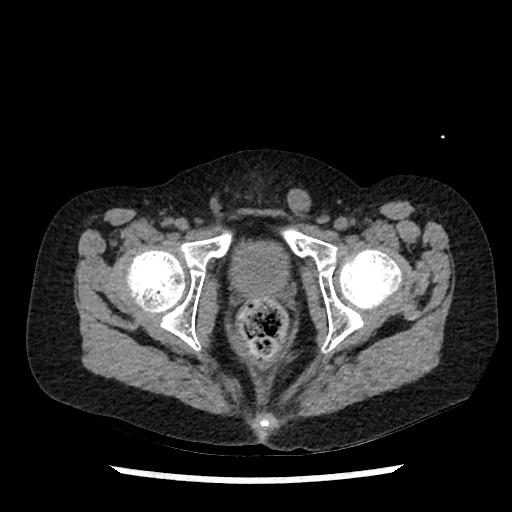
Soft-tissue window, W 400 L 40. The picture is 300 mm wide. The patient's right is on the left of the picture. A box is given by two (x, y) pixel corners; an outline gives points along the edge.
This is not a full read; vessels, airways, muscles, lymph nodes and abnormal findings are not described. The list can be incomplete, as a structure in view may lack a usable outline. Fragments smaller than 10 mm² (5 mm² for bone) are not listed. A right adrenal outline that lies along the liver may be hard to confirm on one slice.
CT, axial slice, male, 10 years old.
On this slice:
- Urinary bladder: outline (254, 239) (274, 240) (285, 249) (289, 260) (289, 275) (284, 288) (280, 291) (257, 295) (245, 294) (238, 291) (232, 283) (231, 265) (236, 246) (241, 242)
- Rectum: outline (260, 297) (277, 301) (284, 308) (288, 320) (287, 334) (283, 345) (273, 361) (263, 370) (259, 370) (253, 365) (241, 347) (235, 325) (236, 316) (241, 306) (250, 299)
- Gonad (testis): (288, 189)-(310, 212)
- Right femoral head: outline (154, 250) (166, 252) (176, 258) (184, 277) (184, 286) (178, 299) (168, 308) (155, 312) (140, 306) (132, 297) (127, 282) (128, 270) (133, 260) (140, 254)
- Left femoral head: outline (367, 250) (376, 250) (388, 256) (397, 265) (401, 275) (399, 284) (393, 293) (379, 304) (364, 308) (354, 304) (345, 296) (340, 286) (340, 273) (343, 267) (355, 256)
- Other bones: outline (224, 234) (230, 237) (227, 249) (222, 255) (209, 258) (203, 269) (204, 276) (193, 321) (197, 345) (193, 347) (161, 325) (164, 316) (184, 302) (192, 282) (190, 272) (193, 269) (197, 270) (199, 268) (196, 266) (192, 267) (187, 263) (182, 246) (190, 242) (207, 240); outline (289, 230) (330, 244) (336, 249) (332, 266) (332, 285) (335, 294) (344, 305) (355, 311) (362, 321) (360, 327) (349, 333) (334, 347) (329, 348) (329, 353) (327, 354) (323, 353) (322, 350) (327, 345) (326, 340) (330, 331) (330, 323) (327, 306) (318, 281) (319, 268) (311, 255) (301, 256) (292, 249) (284, 235)
- Outer skin contour: outline (253, 149) (303, 154) (361, 184) (403, 174) (431, 178) (453, 189) (468, 203) (483, 228) (493, 260) (497, 336) (481, 375) (463, 401) (413, 425) (351, 447) (326, 452) (277, 451) (256, 445) (204, 445) (172, 439) (70, 407) (41, 388) (28, 362) (26, 323) (38, 252) (57, 212) (71, 199) (89, 190) (108, 186) (154, 186) (205, 162)